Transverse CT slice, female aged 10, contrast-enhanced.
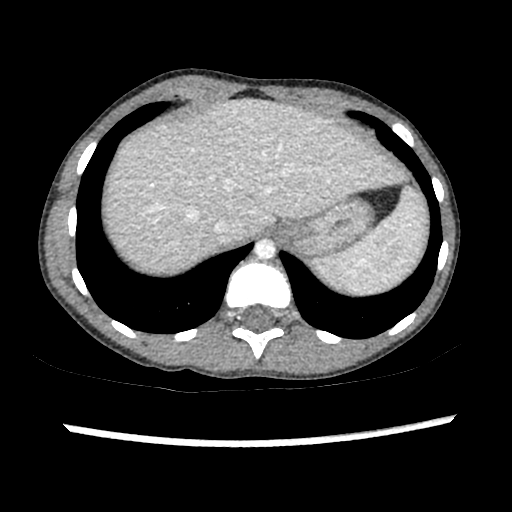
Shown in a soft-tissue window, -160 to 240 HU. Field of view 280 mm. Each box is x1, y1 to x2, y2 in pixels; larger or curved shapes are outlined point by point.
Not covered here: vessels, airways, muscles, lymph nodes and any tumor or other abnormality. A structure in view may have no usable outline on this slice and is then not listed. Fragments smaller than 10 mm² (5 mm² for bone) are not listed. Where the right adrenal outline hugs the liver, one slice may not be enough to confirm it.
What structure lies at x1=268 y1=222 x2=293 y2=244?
Esophagus.
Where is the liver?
Outline [244, 98, 291, 104, 340, 122, 392, 159, 406, 173, 406, 180, 353, 192, 307, 217, 276, 220, 258, 233, 170, 275, 149, 273, 130, 264, 110, 240, 102, 213, 106, 178, 122, 142, 146, 126, 186, 120, 219, 102].
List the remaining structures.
- Spinal canal: x1=241 y1=304 x2=276 y2=333
- Right lung: outline [156, 103, 163, 103, 164, 107, 117, 142, 103, 174, 99, 225, 111, 253, 122, 266, 138, 276, 173, 280, 221, 254, 250, 247, 229, 272, 215, 312, 194, 327, 172, 333, 135, 329, 109, 315, 92, 296, 78, 268, 76, 256, 76, 201, 82, 175, 92, 155, 100, 141, 123, 118, 147, 104]
- Left lung: outline [353, 113, 363, 113, 382, 122, 413, 151, 431, 181, 441, 227, 435, 272, 427, 292, 410, 313, 368, 337, 343, 337, 309, 323, 296, 304, 281, 257, 283, 252, 292, 256, 324, 288, 345, 298, 371, 298, 391, 292, 410, 278, 422, 263, 432, 227, 428, 198, 411, 169, 378, 138, 376, 128]
- Spleen: outline [404, 186, 420, 192, 428, 212, 425, 249, 416, 266, 400, 282, 378, 293, 349, 294, 332, 287, 309, 261, 345, 250, 366, 236, 394, 210]
- Stomach: outline [350, 195, 358, 196, 374, 209, 374, 224, 366, 234, 343, 249, 320, 256, 304, 255, 292, 247, 291, 242, 295, 230, 293, 221, 314, 216]
- Bones: x1=67 y1=207 x2=76 y2=235; x1=72 y1=268 x2=87 y2=294; x1=77 y1=142 x2=95 y2=173; x1=111 y1=321 x2=135 y2=337; x1=175 y1=329 x2=196 y2=341; x1=226 y1=263 x2=289 y2=307; outline [239, 327, 247, 329, 256, 334, 260, 334, 273, 328, 279, 328, 283, 331, 283, 334, 268, 340, 259, 357, 257, 358, 254, 355, 251, 346, 244, 339, 236, 337, 232, 333, 236, 328]; x1=316 y1=330 x2=340 y2=343; x1=389 y1=314 x2=415 y2=335; x1=393 y1=123 x2=413 y2=145; x1=432 y1=178 x2=443 y2=201; x1=438 y1=241 x2=448 y2=269
- Skin surface: outline [189, 68, 252, 78, 309, 78, 340, 82, 373, 96, 415, 128, 437, 159, 451, 187, 459, 239, 444, 295, 428, 321, 413, 336, 368, 365, 332, 378, 312, 381, 255, 377, 223, 379, 136, 363, 91, 336, 60, 305, 41, 272, 38, 237, 44, 205, 62, 161, 80, 136, 126, 93, 160, 74]